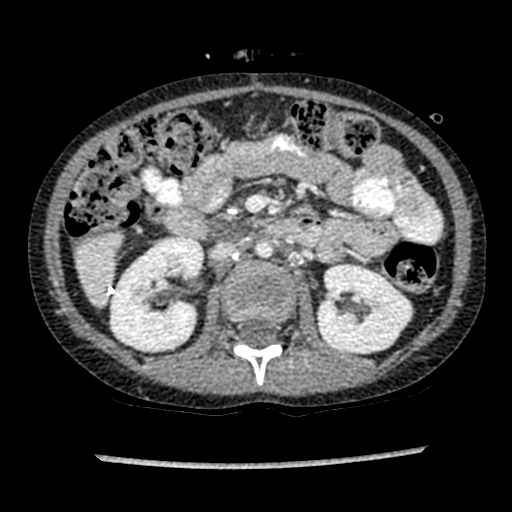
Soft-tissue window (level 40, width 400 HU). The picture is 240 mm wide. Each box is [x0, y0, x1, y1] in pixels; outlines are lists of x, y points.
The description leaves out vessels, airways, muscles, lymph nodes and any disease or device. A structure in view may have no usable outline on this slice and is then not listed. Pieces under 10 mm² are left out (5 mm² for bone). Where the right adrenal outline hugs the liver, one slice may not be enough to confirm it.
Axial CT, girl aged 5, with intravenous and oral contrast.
On this slice:
[{"structure": "large bowel", "location": ["outline 168,108 192,109 211,120 219,138 210,154 191,171 172,172 150,164 138,168 141,190 160,207 160,215 155,221 136,217 126,226 97,229 73,240 62,222 61,209 80,164 118,130", "outline 303,98 363,113 383,126 382,134 371,148 353,158 348,158 339,151 329,153 310,151 295,135 288,114 288,105", "[380, 241, 438, 293]"]},
{"structure": "liver", "location": ["outline 105,231 121,232 121,242 111,291 104,305 97,310 88,300 80,284 75,258 78,246 83,241"]},
{"structure": "right kidney", "location": ["outline 171,235 197,242 202,248 201,263 189,281 176,275 170,278 168,284 153,297 152,307 160,310 177,298 184,298 196,312 195,321 185,343 162,353 138,351 121,343 112,329 114,290 124,272 146,250"]},
{"structure": "small bowel", "location": ["outline 273,134 285,136 320,156 353,165 380,145 392,146 437,206 443,222 443,234 431,242 401,238 377,257 356,257 331,250 328,226 343,209 329,194 294,177 272,174 239,185 215,209 196,209 160,201 143,184 148,170 188,174 235,140"]},
{"structure": "duodenum", "location": ["[163, 207, 213, 237]", "[270, 215, 324, 245]"]},
{"structure": "left kidney", "location": ["outline 339,265 355,265 383,276 411,303 412,315 390,346 373,353 354,354 335,349 322,337 317,312 325,299 323,281 328,270"]},
{"structure": "bone", "location": ["outline 238,345 246,345 256,350 261,350 271,345 278,345 281,348 281,353 279,355 270,358 266,362 263,381 261,384 257,382 254,367 251,362 246,358 237,355 234,352 234,349"]},
{"structure": "body surface (skin)", "location": ["outline 238,71 316,74 369,88 429,124 468,171 479,196 486,230 483,298 471,328 458,347 420,381 378,397 321,407 267,403 223,409 176,407 138,399 108,386 75,361 47,327 30,281 28,230 37,192 56,158 91,122 142,92 201,74"]}]